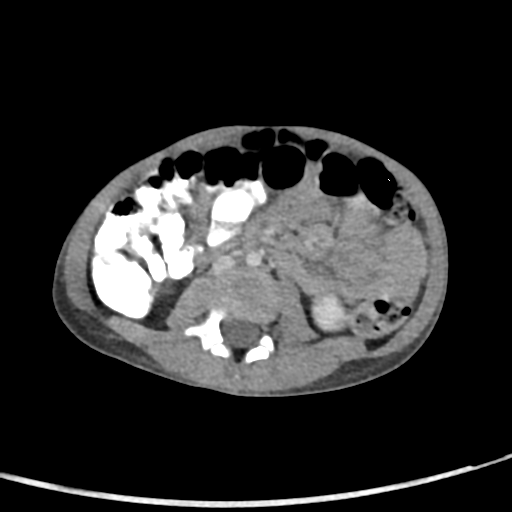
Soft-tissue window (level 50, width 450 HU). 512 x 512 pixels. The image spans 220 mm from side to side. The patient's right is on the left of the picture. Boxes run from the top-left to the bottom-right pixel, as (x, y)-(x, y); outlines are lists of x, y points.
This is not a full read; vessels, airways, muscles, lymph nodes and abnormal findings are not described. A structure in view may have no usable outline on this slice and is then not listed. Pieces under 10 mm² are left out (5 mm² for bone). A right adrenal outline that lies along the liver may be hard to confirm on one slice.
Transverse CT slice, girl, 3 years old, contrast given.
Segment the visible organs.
- Large intestine: outline (105, 252) (125, 254) (136, 261) (153, 281) (155, 285) (154, 296) (149, 310) (143, 317) (137, 319) (127, 317) (105, 304) (98, 295) (92, 278) (91, 263) (95, 255); outline (259, 127) (287, 127) (297, 131) (306, 138) (317, 135) (321, 136) (331, 144) (331, 147) (316, 163) (311, 161) (300, 147) (292, 143) (276, 144) (265, 150) (250, 150) (240, 147) (237, 142) (238, 136) (247, 130); (348, 297)-(413, 338); outline (364, 155) (375, 155) (382, 159) (398, 178) (417, 210) (417, 219) (413, 223) (389, 224) (372, 215) (360, 192) (356, 174) (356, 162); 18.1 cm²
- Small intestine: outline (221, 143) (251, 152) (292, 145) (313, 164) (318, 164) (331, 150) (350, 156) (354, 162) (357, 189) (369, 214) (388, 226) (410, 226) (422, 238) (426, 269) (416, 294) (350, 298) (327, 289) (308, 294) (271, 260) (261, 246) (250, 247) (236, 257) (218, 255) (201, 271) (162, 281) (152, 278) (139, 261) (123, 251) (92, 251) (96, 234) (112, 205) (127, 195) (158, 160) (179, 150) (207, 148); 62.2 cm²
- Left kidney: (311, 291)-(345, 332); 2.2 cm²
- Bones: outline (212, 310) (221, 310) (224, 313) (224, 315) (219, 321) (218, 326) (220, 335) (222, 337) (221, 343) (228, 351) (228, 355) (226, 357) (215, 355) (208, 348) (204, 349) (202, 346) (201, 338) (198, 335) (187, 335) (185, 333) (185, 331) (188, 328) (200, 326) (203, 324) (210, 316); (246, 336)-(273, 362)
- Skin surface: outline (250, 122) (317, 127) (356, 139) (409, 170) (433, 199) (447, 241) (445, 296) (427, 338) (406, 361) (391, 371) (350, 387) (318, 393) (277, 397) (233, 395) (167, 379) (110, 357) (80, 340) (61, 319) (53, 296) (56, 263) (70, 228) (89, 200) (118, 172) (178, 140) (204, 130) (238, 127)